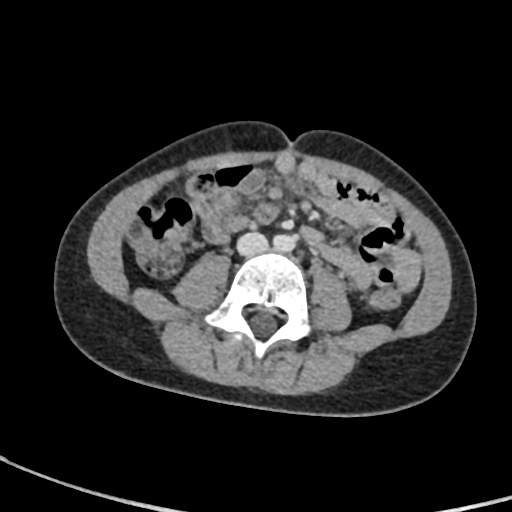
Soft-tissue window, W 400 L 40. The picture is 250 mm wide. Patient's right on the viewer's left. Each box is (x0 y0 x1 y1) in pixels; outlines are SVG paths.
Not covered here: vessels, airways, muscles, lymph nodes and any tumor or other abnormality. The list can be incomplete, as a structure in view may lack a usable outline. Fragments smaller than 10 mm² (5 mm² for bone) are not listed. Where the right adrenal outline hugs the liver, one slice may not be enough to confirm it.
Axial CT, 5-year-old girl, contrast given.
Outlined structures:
| Label | Position |
|---|---|
| Large intestine | outline M174 195L184 198L192 205L195 213L194 232L183 246L184 262L178 272L169 278H156L139 267L127 239V224L131 214L141 205L148 204L159 210L163 202Z; (186 163 253 197); (368 288 401 309); 14.9 cm² |
| Small intestine | outline M285 152L291 153L298 164L308 162L389 199L407 221L413 247L420 260L419 279L413 290L403 293L393 284L377 283L367 291L356 289L336 265L303 239L300 227L309 226L332 245L352 250L369 228L352 227L324 212L308 198L295 195L276 172L268 177L263 187L243 195L239 201L244 215L264 202L277 204L280 211L271 222L262 225L253 219L233 231L229 241L222 245L210 243L203 236L194 200L236 188L255 170L269 169L277 156Z; 30.4 cm² |
| Bones | outline M265 254L282 256L300 271L309 328L296 340L284 338L272 342L258 356L255 342L248 335L239 331H227L209 323L206 317L225 300L243 265L252 258Z with a hole M249 302L277 305L288 313L287 323L264 344L253 339L241 316L242 306Z |
| Skin surface | outline M236 120L266 122L290 133L334 130L362 140L413 176L446 214L469 258L475 284L476 315L473 335L461 365L435 395L406 409L362 417L301 415L254 409L182 395L125 379L92 361L68 337L54 301V266L62 235L77 210L108 181L166 144L202 128Z |